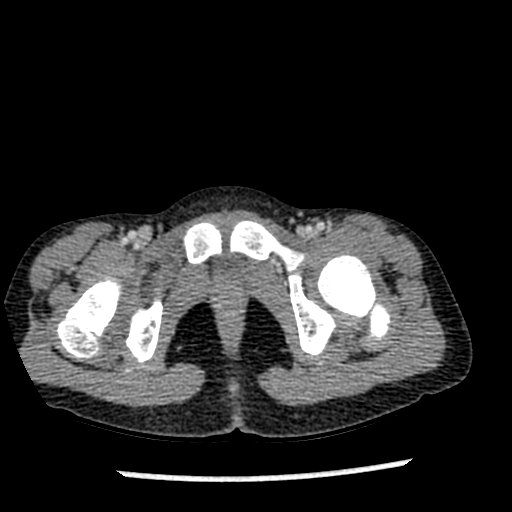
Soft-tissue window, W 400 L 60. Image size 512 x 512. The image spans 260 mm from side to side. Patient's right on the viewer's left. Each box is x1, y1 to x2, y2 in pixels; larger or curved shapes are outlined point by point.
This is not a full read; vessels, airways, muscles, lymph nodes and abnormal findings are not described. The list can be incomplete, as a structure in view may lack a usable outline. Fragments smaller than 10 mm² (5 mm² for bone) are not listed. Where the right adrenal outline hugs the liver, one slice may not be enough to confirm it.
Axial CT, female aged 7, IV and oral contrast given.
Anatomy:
Right proximal femur at outline [105, 281, 114, 282, 119, 289, 115, 311, 97, 336, 98, 350, 88, 357, 75, 355, 63, 345, 58, 326, 67, 312, 91, 286]. The urinary bladder is at x1=217 y1=257 x2=237 y2=276. Rectum: x1=222 y1=309 x2=238 y2=330. Left proximal femur at outline [339, 255, 355, 256, 369, 270, 376, 292, 376, 301, 384, 307, 390, 320, 384, 335, 376, 336, 371, 333, 369, 313, 363, 317, 344, 312, 330, 305, 322, 297, 318, 287, 322, 271, 332, 258]. Other bones: x1=126 y1=301 x2=162 y2=362; x1=184 y1=223 x2=221 y2=263; outline [242, 221, 251, 221, 261, 225, 282, 246, 296, 254, 303, 255, 302, 260, 294, 269, 288, 270, 285, 261, 274, 251, 271, 251, 263, 260, 253, 258, 240, 251, 231, 251, 230, 237, 235, 226]; outline [295, 274, 301, 278, 301, 287, 305, 297, 328, 313, 335, 324, 323, 349, 315, 355, 304, 351, 299, 343, 298, 327, 290, 300, 290, 283, 288, 278]. The skin surface is at outline [226, 185, 260, 190, 300, 207, 352, 208, 373, 212, 391, 218, 416, 233, 435, 256, 467, 326, 471, 362, 464, 378, 448, 389, 371, 421, 329, 433, 292, 438, 240, 433, 201, 438, 148, 435, 89, 421, 50, 404, 24, 364, 5, 306, 6, 291, 28, 247, 50, 228, 71, 220, 100, 214, 155, 212, 197, 190].